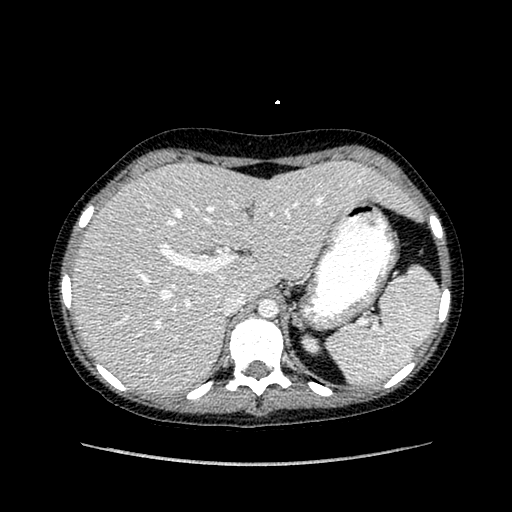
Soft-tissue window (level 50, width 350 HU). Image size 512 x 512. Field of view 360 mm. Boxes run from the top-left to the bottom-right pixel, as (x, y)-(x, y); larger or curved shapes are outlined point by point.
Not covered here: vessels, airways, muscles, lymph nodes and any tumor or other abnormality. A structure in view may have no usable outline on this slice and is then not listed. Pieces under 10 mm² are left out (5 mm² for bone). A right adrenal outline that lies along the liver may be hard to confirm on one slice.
Axial CT, female, 13 years old, IV and oral contrast given.
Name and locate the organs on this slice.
- Liver: outline (338, 160) (364, 164) (386, 176) (416, 204) (423, 221) (368, 200) (359, 200) (344, 207) (333, 220) (304, 279) (272, 283) (234, 311) (227, 319) (221, 349) (212, 368) (199, 382) (185, 390) (174, 393) (145, 391) (125, 383) (98, 361) (78, 326) (73, 302) (73, 273) (88, 228) (118, 190) (150, 170) (179, 162) (209, 164) (265, 180)
- Spinal canal: (247, 361)-(267, 377)
- Left adrenal gland: (294, 317)-(305, 330)
- Stomach: outline (362, 202) (377, 207) (389, 223) (395, 239) (393, 263) (379, 294) (363, 311) (338, 327) (314, 329) (301, 319) (299, 302) (338, 218) (349, 207)
- Left kidney: (300, 335)-(319, 353)
- Spleen: outline (415, 264) (429, 273) (439, 290) (436, 317) (428, 335) (411, 358) (382, 381) (369, 385) (349, 384) (329, 354) (325, 340) (345, 327) (376, 325) (381, 314) (379, 300) (382, 293) (393, 279)
- Bones: (61, 275)-(72, 307); (79, 206)-(93, 227); outline (99, 365) (118, 379) (125, 389) (119, 390) (108, 382) (98, 371) (97, 366); outline (208, 382) (211, 383) (210, 387) (204, 394) (194, 400) (188, 398) (187, 395) (192, 390); outline (250, 318) (271, 322) (279, 330) (282, 337) (279, 368) (282, 375) (290, 382) (288, 386) (283, 387) (278, 383) (270, 383) (260, 394) (254, 392) (247, 385) (238, 385) (234, 390) (226, 387) (235, 379) (235, 361) (229, 348) (231, 333) (238, 324) with a hole (255, 359) (259, 359) (275, 369) (267, 377) (259, 380) (241, 374) (240, 371); (309, 382)-(331, 396); outline (409, 363) (412, 363) (414, 365) (411, 371) (392, 386) (386, 387) (385, 385) (392, 376); (429, 216)-(442, 237); (438, 289)-(449, 321)
- Skin surface: outline (175, 128) (214, 128) (246, 134) (283, 134) (321, 128) (357, 130) (387, 143) (415, 169) (443, 206) (455, 230) (463, 263) (463, 299) (459, 320) (445, 353) (414, 392) (390, 407) (343, 419) (267, 427) (225, 427) (147, 419) (113, 405) (82, 380) (64, 352) (50, 311) (48, 274) (56, 239) (75, 203) (113, 164) (140, 142)